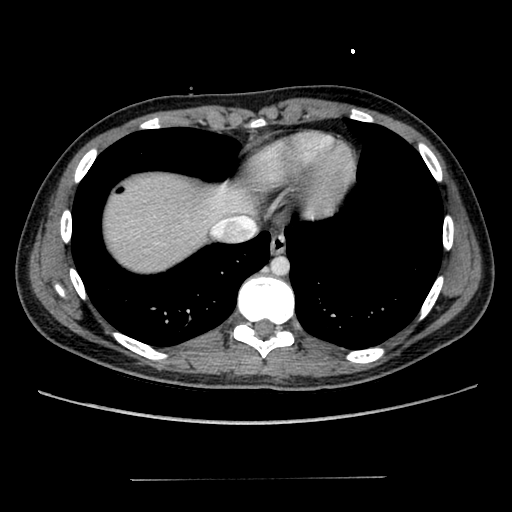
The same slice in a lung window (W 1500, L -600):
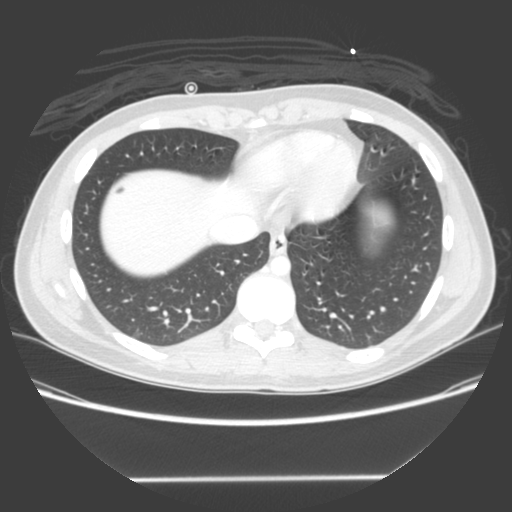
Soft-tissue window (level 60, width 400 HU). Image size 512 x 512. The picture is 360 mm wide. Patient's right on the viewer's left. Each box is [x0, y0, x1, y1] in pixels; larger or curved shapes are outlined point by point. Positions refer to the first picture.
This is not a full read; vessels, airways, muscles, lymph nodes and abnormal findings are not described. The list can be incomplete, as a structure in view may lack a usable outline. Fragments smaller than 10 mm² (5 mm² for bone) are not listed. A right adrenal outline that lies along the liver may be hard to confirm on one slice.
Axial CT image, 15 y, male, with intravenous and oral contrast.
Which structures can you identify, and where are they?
[{"structure": "vertebral canal", "location": ["outline 261,320 267,320 273,326 273,331 267,336 263,336 255,331 255,325"]},
{"structure": "right lung", "location": ["outline 164,128 194,128 236,140 239,147 233,171 222,179 205,179 180,171 145,169 120,178 105,197 99,219 101,241 109,257 130,274 156,276 175,268 207,246 241,244 262,232 269,234 269,257 241,282 233,309 220,323 178,343 153,345 123,333 92,302 72,255 72,209 82,179 100,154 129,134 with a hole 187,308 193,318 190,322 187,321"]},
{"structure": "left lung", "location": ["outline 348,120 382,126 415,150 435,182 443,210 439,267 419,309 406,325 386,339 358,349 313,335 303,327 296,314 296,294 290,279 285,234 301,222 316,223 334,217 361,187 356,175 364,143 349,129 with a hole 372,207 384,209 389,215 389,223 374,227 367,214"]},
{"structure": "heart", "location": ["outline 306,130 323,131 342,138 351,146 355,156 355,176 348,191 331,215 314,220 301,214 284,155 273,144 283,136"]},
{"structure": "esophagus", "location": ["outline 278,235 282,236 285,241 284,248 281,252 272,255 271,242 273,238"]},
{"structure": "liver", "location": ["outline 148,172 171,174 205,186 237,179 255,200 258,218 247,214 225,215 209,226 208,241 181,260 153,273 126,269 113,259 104,243 103,210 108,196 120,182", "outline 268,145 272,145 283,158 285,167 285,181 283,184 277,187 266,190 258,190 252,187 244,179 243,171 249,159"]},
{"structure": "bone", "location": ["[55, 285, 64, 295]", "outline 65,211 68,211 71,217 71,233 69,239 66,242 62,238 60,232 61,217", "outline 71,269 73,269 76,272 81,280 85,294 83,298 76,291 72,283 70,278", "outline 90,150 95,150 95,158 84,175 78,181 76,181 76,168 81,159", "outline 116,333 119,333 138,342 141,342 149,346 154,351 164,354 165,357 161,359 150,359 143,355 140,355 120,343 114,336 114,334", "[141, 118, 159, 127]", "outline 239,325 246,325 252,329 254,331 254,335 262,341 267,341 272,337 276,337 279,331 287,331 292,335 293,342 288,346 275,347 271,349 264,357 262,357 261,354 253,346 240,341 234,337 234,329", "outline 261,277 278,279 285,283 292,292 292,314 281,323 275,323 266,317 251,321 239,309 238,298 243,285 252,279", "[251, 119, 264, 127]", "[294, 323, 300, 329]", "outline 373,348 379,348 382,351 381,355 373,361 365,363 353,362 349,360 347,357 354,351", "[351, 110, 371, 121]", "outline 420,144 423,144 435,156 441,169 441,179 436,179 432,174 420,153", "outline 439,277 441,277 443,280 441,288 433,305 429,311 421,318 422,306 434,283", "outline 447,216 451,219 453,224 452,245 448,249 443,243 444,220"]},
{"structure": "body surface (skin)", "location": ["outline 316,84 358,88 395,102 435,132 458,161 483,215 494,265 489,303 466,334 412,367 373,383 348,389 284,393 265,389 199,391 142,381 77,356 49,341 35,328 22,307 16,288 15,265 20,235 45,177 85,130 117,110 160,96 231,94"]}]